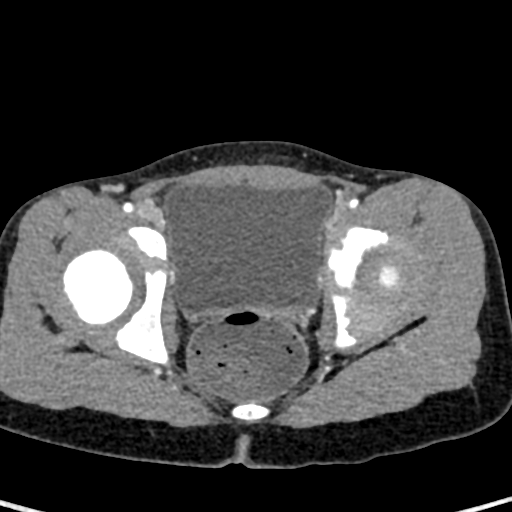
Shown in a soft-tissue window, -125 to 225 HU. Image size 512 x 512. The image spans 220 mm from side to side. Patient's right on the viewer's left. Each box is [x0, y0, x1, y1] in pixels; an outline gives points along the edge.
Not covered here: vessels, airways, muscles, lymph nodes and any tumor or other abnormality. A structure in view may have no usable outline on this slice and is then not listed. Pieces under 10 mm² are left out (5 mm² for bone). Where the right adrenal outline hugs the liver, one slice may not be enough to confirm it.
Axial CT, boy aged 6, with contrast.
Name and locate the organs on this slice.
The urinary bladder is at outline 184,182 326,186 331,192 332,204 321,233 320,288 314,306 295,313 255,307 202,315 183,311 176,295 165,201 170,190; about 35.9 cm² on this slice. Rectum: outline 245,310 264,312 286,321 302,336 308,351 307,367 298,381 280,395 257,402 236,402 218,396 192,378 187,364 190,339 201,325 222,314; about 16.4 cm² on this slice. The right proximal femur is at outline 95,251 107,252 115,256 122,263 131,285 130,298 124,309 112,319 102,322 90,322 81,317 64,284 68,266 78,257; about 6.9 cm² on this slice. Left proximal femur at [379, 266, 398, 287]. The other bones are at outline 158,270 165,274 165,285 160,308 161,333 167,357 163,363 152,361 121,348 116,339 118,331 130,321 146,300 146,273 153,274; outline 134,227 146,227 156,231 161,235 165,243 165,259 162,259 157,256 149,256 139,247 136,240 129,233 129,230; [233, 404, 267, 419]; outline 354,227 378,230 385,233 387,240 384,243 381,242 375,246 373,245 366,248 362,252 360,261 355,268 351,285 349,287 341,286 337,283 335,279 335,272 330,268 328,260 333,249 342,249 342,240 346,237 348,231; outline 334,296 343,297 346,300 346,307 343,315 349,320 349,322 345,327 345,330 348,335 355,340 350,345 339,346 336,343 338,335 338,323 335,305 333,301. Outer skin contour at outline 242,140 292,142 357,164 420,174 459,191 480,210 493,233 510,285 510,290 507,289 511,310 510,414 467,437 409,453 350,465 285,470 200,469 135,462 67,449 1,431 1,224 27,201 57,186 131,170 195,146.